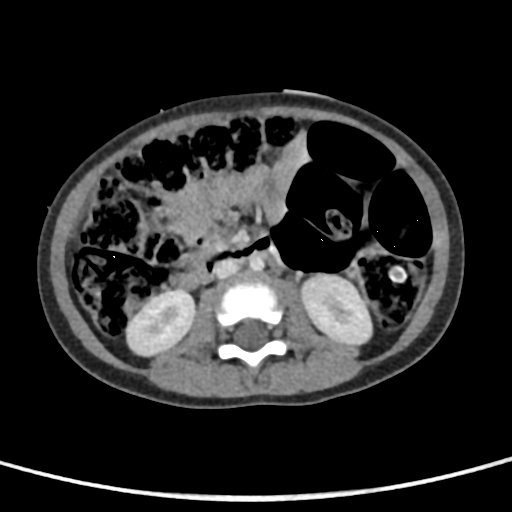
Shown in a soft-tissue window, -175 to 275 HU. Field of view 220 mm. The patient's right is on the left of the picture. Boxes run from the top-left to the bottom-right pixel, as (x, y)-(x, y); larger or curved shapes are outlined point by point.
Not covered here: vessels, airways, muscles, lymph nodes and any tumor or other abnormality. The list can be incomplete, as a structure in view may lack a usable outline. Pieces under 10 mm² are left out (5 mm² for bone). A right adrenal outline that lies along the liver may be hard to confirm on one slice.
Axial CT, 3 y, female, with contrast.
On this slice:
- Large intestine: outline (242, 112) (293, 117) (301, 125) (300, 132) (287, 147) (265, 155) (247, 171) (217, 173) (191, 183) (179, 192) (158, 192) (166, 226) (182, 245) (182, 254) (176, 263) (186, 271) (175, 273) (167, 286) (135, 310) (118, 336) (105, 335) (79, 301) (70, 273) (72, 253) (99, 178) (114, 171) (113, 163) (119, 157) (154, 137) (188, 131); outline (321, 119) (358, 126) (384, 142) (395, 154) (398, 164) (413, 177) (427, 205) (433, 242) (426, 256) (426, 278) (413, 309) (397, 329) (386, 330) (377, 321) (353, 269) (337, 273) (301, 273) (287, 267) (276, 251) (270, 226) (284, 212) (284, 198) (294, 172) (308, 160) (306, 130) (311, 123)
- Right kidney: outline (176, 290) (187, 292) (195, 304) (193, 320) (188, 330) (176, 343) (159, 353) (150, 356) (134, 353) (126, 342) (126, 331) (130, 322) (152, 298) (163, 292)
- Small intestine: outline (303, 129) (306, 159) (294, 169) (288, 180) (280, 215) (269, 223) (259, 203) (226, 208) (223, 216) (214, 221) (233, 230) (235, 233) (230, 245) (214, 248) (203, 255) (198, 286) (190, 290) (173, 287) (174, 277) (188, 271) (178, 262) (188, 247) (182, 237) (168, 226) (160, 193) (178, 194) (210, 177) (225, 173) (243, 174) (261, 163) (271, 167) (298, 139)
- Duodenum: outline (265, 232) (271, 239) (271, 247) (267, 255) (265, 256) (256, 254) (241, 262) (219, 262) (214, 268) (212, 279) (206, 283) (202, 281) (201, 263) (203, 258) (209, 252) (221, 248) (239, 246)
- Spinal canal: (235, 323)-(267, 352)
- Left kidney: outline (316, 275) (339, 276) (350, 282) (359, 292) (372, 324) (372, 334) (368, 341) (361, 345) (348, 345) (330, 337) (316, 326) (304, 307) (300, 292) (303, 283)
- Bones: (218, 284)-(281, 325); outline (272, 341) (280, 341) (284, 343) (286, 346) (284, 353) (269, 353) (254, 366) (250, 365) (243, 359) (236, 356) (222, 358) (219, 353) (219, 348) (223, 345) (228, 344) (236, 345) (247, 352) (256, 352) (267, 343)
- Skin surface: outline (274, 90) (315, 92) (360, 108) (405, 134) (439, 168) (459, 209) (465, 247) (461, 292) (447, 328) (421, 359) (396, 375) (366, 389) (307, 405) (193, 409) (145, 399) (97, 379) (63, 349) (50, 328) (40, 297) (37, 277) (39, 242) (48, 209) (61, 186) (105, 142) (157, 112) (200, 98)